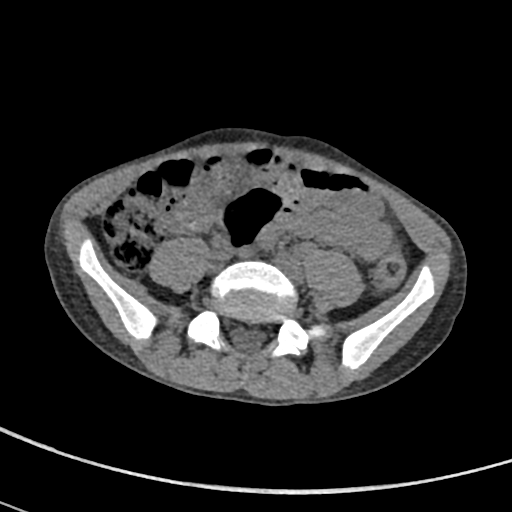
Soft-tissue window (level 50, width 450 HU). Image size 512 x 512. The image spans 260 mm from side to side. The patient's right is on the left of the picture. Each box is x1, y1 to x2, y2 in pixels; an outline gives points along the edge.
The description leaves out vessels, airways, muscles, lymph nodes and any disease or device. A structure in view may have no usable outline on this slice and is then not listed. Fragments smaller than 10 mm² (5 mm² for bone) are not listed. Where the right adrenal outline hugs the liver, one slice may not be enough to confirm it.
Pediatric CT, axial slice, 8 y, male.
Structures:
- Small intestine: outline [257, 148, 269, 148, 305, 166, 346, 172, 363, 179, 388, 206, 401, 249, 385, 251, 367, 270, 348, 252, 309, 238, 292, 239, 268, 253, 244, 255, 243, 251, 255, 243, 284, 207, 284, 199, 260, 183, 232, 196, 219, 211, 219, 223, 230, 252, 213, 249, 209, 245, 209, 237, 204, 234, 169, 237, 157, 214, 157, 205, 166, 185, 154, 166, 167, 159, 216, 156]; about 43.3 cm² on this slice
- Large intestine: outline [149, 167, 156, 170, 164, 183, 162, 195, 156, 205, 156, 215, 167, 237, 153, 254, 147, 271, 135, 277, 123, 272, 110, 261, 110, 248, 100, 224, 100, 215, 136, 174]; outline [257, 185, 264, 186, 277, 194, 282, 199, 283, 205, 252, 244, 235, 249, 226, 238, 220, 221, 220, 213, 228, 201]; x1=370 y1=252 x2=407 y2=299; about 23.0 cm² on this slice
- Skeleton: outline [86, 240, 90, 241, 99, 264, 108, 276, 126, 293, 144, 306, 155, 318, 155, 323, 148, 337, 136, 338, 127, 330, 111, 298, 98, 282, 80, 265, 80, 250]; x1=188 y1=311 x2=220 y2=349; x1=213 y1=262 x2=293 y2=297; outline [280, 316, 293, 320, 306, 332, 313, 328, 319, 328, 322, 332, 316, 336, 311, 337, 307, 341, 305, 348, 300, 349, 298, 354, 285, 353, 281, 355, 274, 355, 273, 352, 279, 344, 278, 334, 280, 328, 284, 323, 282, 319, 279, 317]; outline [425, 266, 429, 269, 432, 276, 433, 294, 388, 332, 363, 363, 353, 369, 344, 365, 343, 345, 347, 337, 377, 321, 401, 303, 412, 290]
- Outer skin contour: outline [221, 127, 246, 127, 327, 142, 416, 198, 450, 225, 465, 255, 465, 296, 448, 335, 420, 365, 394, 383, 361, 396, 328, 403, 269, 406, 214, 399, 174, 389, 112, 359, 80, 332, 58, 300, 45, 260, 46, 232, 59, 202, 73, 187, 94, 174, 163, 150, 199, 132]